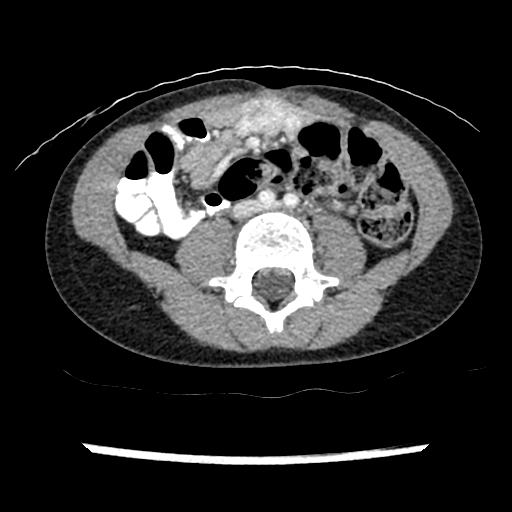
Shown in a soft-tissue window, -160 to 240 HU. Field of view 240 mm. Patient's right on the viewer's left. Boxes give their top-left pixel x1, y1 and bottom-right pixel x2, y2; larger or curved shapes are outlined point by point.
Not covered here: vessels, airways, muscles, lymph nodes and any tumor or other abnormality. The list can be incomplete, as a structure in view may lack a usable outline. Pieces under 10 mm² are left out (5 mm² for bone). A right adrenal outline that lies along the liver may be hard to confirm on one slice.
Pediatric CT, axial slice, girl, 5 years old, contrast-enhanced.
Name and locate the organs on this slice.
Small intestine: outline [265, 94, 285, 99, 318, 117, 299, 126, 292, 141, 283, 131, 273, 137, 252, 134, 225, 154, 207, 181, 231, 204, 223, 213, 201, 220, 184, 236, 174, 239, 168, 235, 144, 235, 115, 212, 114, 194, 122, 171, 153, 128, 173, 119, 226, 108]
Large intestine: outline [314, 121, 362, 128, 396, 162, 409, 186, 414, 211, 411, 232, 400, 244, 382, 249, 367, 242, 356, 229, 359, 206, 352, 197, 305, 196, 285, 189, 265, 188, 232, 202, 218, 191, 216, 179, 228, 164, 243, 156, 274, 148, 290, 151, 298, 130]
Bones: outline [264, 212, 280, 212, 303, 224, 311, 242, 313, 268, 323, 276, 338, 280, 336, 285, 323, 289, 318, 301, 314, 300, 312, 305, 301, 306, 288, 314, 281, 331, 272, 332, 259, 314, 229, 302, 225, 298, 224, 287, 209, 284, 213, 278, 227, 278, 234, 272, 239, 233, 249, 221] with a hole [266, 266, 288, 268, 295, 276, 297, 297, 274, 313, 265, 310, 251, 295, 253, 273]
Skin surface: outline [223, 77, 246, 78, 274, 86, 328, 84, 364, 92, 396, 110, 443, 151, 471, 195, 482, 242, 480, 264, 473, 285, 445, 321, 406, 344, 355, 359, 279, 367, 210, 368, 161, 361, 130, 351, 90, 328, 67, 306, 50, 275, 45, 236, 52, 196, 68, 163, 93, 134, 126, 110, 163, 92]